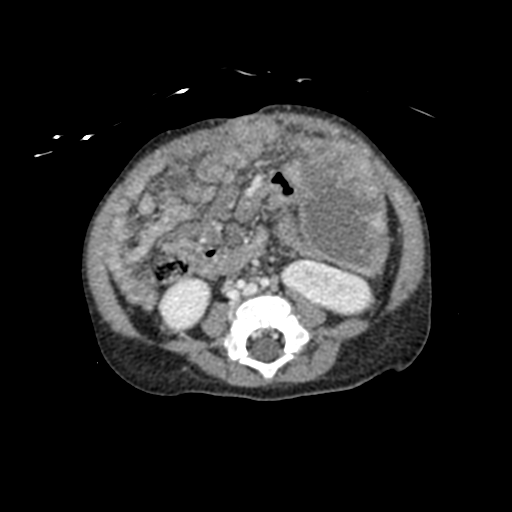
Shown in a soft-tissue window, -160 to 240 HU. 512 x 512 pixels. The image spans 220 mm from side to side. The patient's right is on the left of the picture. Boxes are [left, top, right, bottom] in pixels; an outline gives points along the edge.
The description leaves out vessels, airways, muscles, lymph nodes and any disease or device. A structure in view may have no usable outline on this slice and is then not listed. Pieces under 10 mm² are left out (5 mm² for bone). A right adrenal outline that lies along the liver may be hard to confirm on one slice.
Axial CT image, male, younger than 2 years, contrast-enhanced.
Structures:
Large intestine: outline 257,121 276,123 279,126 278,134 268,140 218,147 189,159 172,161 133,200 127,216 128,229 122,247 123,264 140,284 153,289 158,299 147,311 130,303 118,289 106,260 110,220 127,185 145,167 185,140; outline 287,205 291,206 294,210 295,222 301,239 319,257 315,258 299,254 290,249 283,242 280,237 279,226 282,211
Small intestine: outline 282,125 290,132 301,131 308,138 298,148 299,205 287,204 281,210 279,239 270,233 262,255 250,259 237,272 221,274 217,280 194,273 158,288 139,282 126,267 124,250 140,245 141,231 160,218 163,203 159,201 149,214 141,215 136,209 137,198 145,190 154,196 166,190 165,171 171,163 183,162 215,149 267,142 278,136 with a hole 278,143 289,147 292,153 290,160 268,173 267,181 252,199 245,194 239,196 239,189 233,182 237,172 254,161 267,146 with a hole 258,212 263,218 269,218 273,226 270,228 260,223 247,245 239,236 244,230 236,223 227,224 224,232 211,224 215,216 223,221 233,216 243,223
Right kidney: [158, 279, 210, 334]
Left kidney: outline 301,260 316,261 360,277 368,284 373,293 371,305 358,314 343,314 323,307 294,292 284,283 281,275 285,267
Spleen: outline 311,138 332,142 350,152 371,172 379,185 386,210 389,254 385,270 378,278 368,278 338,265 304,234 300,211 302,176 299,148
Bones: outline 260,296 277,296 283,299 290,307 289,313 295,317 308,335 308,339 297,351 292,353 293,356 280,365 270,377 266,377 255,367 241,363 238,358 232,359 224,344 231,334 238,308 248,300 with a hole 268,326 276,327 283,332 285,354 271,364 264,364 246,356 245,340 255,329
Skin surface: outline 277,104 312,106 348,120 376,144 414,191 425,215 430,241 431,317 426,340 417,356 407,365 355,387 329,393 254,400 195,393 161,395 144,391 127,382 110,366 94,333 81,273 82,247 90,219 122,169 155,136 201,120 236,116